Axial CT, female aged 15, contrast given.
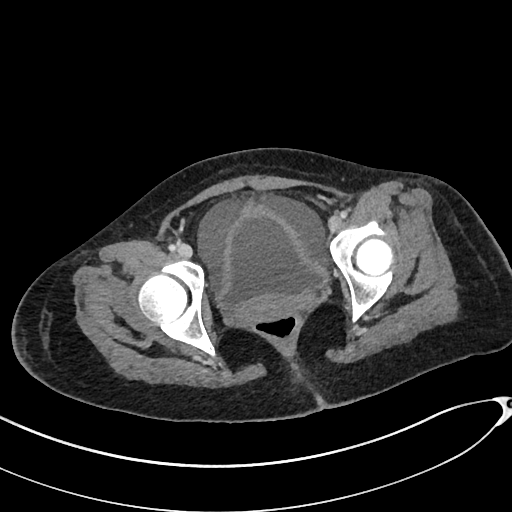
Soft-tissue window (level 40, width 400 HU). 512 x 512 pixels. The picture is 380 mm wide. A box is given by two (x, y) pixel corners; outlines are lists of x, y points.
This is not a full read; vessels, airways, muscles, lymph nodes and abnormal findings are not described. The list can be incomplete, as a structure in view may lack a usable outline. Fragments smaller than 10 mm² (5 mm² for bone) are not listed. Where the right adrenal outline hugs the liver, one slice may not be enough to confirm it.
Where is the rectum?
Outline (296, 312) (300, 315) (300, 321) (293, 341) (293, 352) (289, 357) (268, 337) (252, 328) (252, 323) (256, 320); 6.9 cm².
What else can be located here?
Right femoral head: outline (158, 275) (165, 275) (172, 278) (183, 288) (186, 294) (186, 303) (181, 313) (175, 319) (165, 323) (153, 321) (147, 317) (142, 311) (138, 300) (138, 295) (143, 284) (148, 279); 10.0 cm²
Urinary bladder: outline (249, 199) (292, 226) (324, 273) (323, 282) (317, 289) (306, 293) (263, 295) (238, 305) (222, 300) (220, 289) (225, 273) (226, 238); 39.6 cm²
Left femoral head: outline (372, 239) (378, 239) (385, 242) (391, 249) (391, 262) (388, 268) (381, 273) (377, 274) (371, 274) (363, 271) (358, 266) (357, 263) (357, 252) (359, 247) (363, 243); 5.6 cm²
Other bones: outline (179, 261) (188, 261) (198, 265) (203, 272) (204, 283) (200, 311) (203, 326) (213, 347) (213, 355) (184, 341) (170, 337) (160, 326) (175, 320) (180, 315) (182, 316) (192, 304) (193, 298) (190, 287) (181, 278) (162, 270) (166, 265); outline (371, 221) (374, 221) (383, 233) (370, 234) (355, 245) (349, 257) (351, 267) (363, 275) (377, 275) (383, 272) (385, 274) (390, 271) (392, 277) (382, 295) (354, 321) (352, 319) (350, 287) (332, 257) (330, 244) (340, 232) (346, 229) (362, 227)
Skin surface: outline (257, 148) (306, 150) (372, 168) (423, 174) (456, 190) (475, 210) (510, 260) (511, 344) (491, 353) (473, 355) (444, 365) (348, 405) (296, 419) (256, 423) (163, 421) (102, 409) (61, 395) (24, 368) (12, 344) (12, 323) (22, 297) (47, 268) (176, 172) (208, 158)